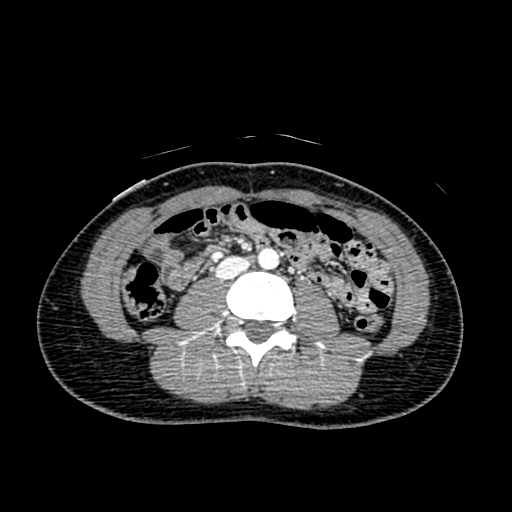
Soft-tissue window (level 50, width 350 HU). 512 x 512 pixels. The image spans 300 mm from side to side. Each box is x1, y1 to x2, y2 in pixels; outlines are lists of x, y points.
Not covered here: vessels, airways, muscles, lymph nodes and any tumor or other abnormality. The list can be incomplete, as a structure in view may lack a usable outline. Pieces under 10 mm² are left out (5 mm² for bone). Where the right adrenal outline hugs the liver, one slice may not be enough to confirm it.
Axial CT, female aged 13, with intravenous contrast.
Anatomy:
Large intestine: x1=120 y1=261 x2=165 y2=322; x1=353 y1=312 x2=385 y2=335
Small intestine: outline [263, 198, 327, 212, 372, 242, 386, 257, 393, 272, 390, 304, 370, 314, 354, 311, 333, 292, 300, 271, 282, 245, 270, 239, 268, 246, 257, 250, 246, 234, 224, 221, 220, 221, 207, 238, 198, 237, 190, 230, 168, 241, 172, 249, 183, 253, 184, 259, 202, 251, 208, 244, 230, 251, 229, 254, 222, 249, 212, 251, 182, 290, 163, 285, 159, 267, 141, 254, 149, 233, 178, 212, 238, 201, 251, 204] with a hole [316, 256, 321, 263, 332, 258, 347, 260, 351, 269, 349, 279, 314, 271, 310, 264]
Bones: outline [258, 272, 275, 275, 286, 283, 291, 293, 295, 313, 280, 322, 279, 320, 270, 319, 241, 318, 232, 312, 226, 301, 230, 288, 242, 276]; outline [282, 330, 295, 336, 295, 340, 291, 344, 292, 346, 287, 349, 284, 349, 279, 345, 274, 345, 260, 358, 256, 365, 252, 363, 251, 356, 241, 346, 229, 346, 226, 343, 227, 337, 231, 333, 236, 331, 242, 331, 252, 343, 260, 344, 265, 342, 273, 334]
Skin surface: outline [208, 161, 298, 162, 314, 166, 373, 190, 407, 213, 441, 251, 461, 300, 463, 342, 455, 370, 444, 388, 429, 402, 402, 417, 348, 429, 310, 429, 258, 420, 187, 425, 135, 423, 97, 411, 68, 394, 50, 374, 36, 333, 38, 300, 54, 263, 80, 229, 123, 190, 167, 170]